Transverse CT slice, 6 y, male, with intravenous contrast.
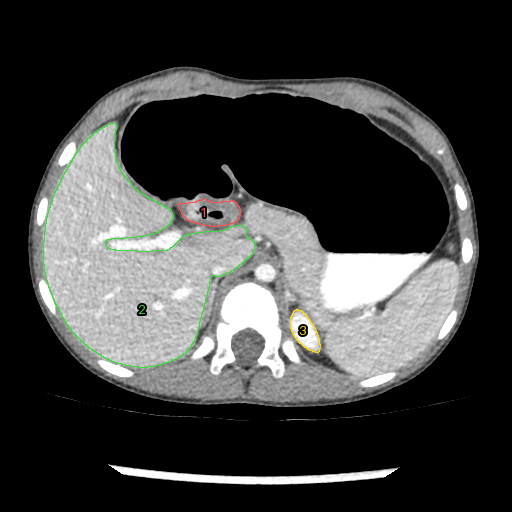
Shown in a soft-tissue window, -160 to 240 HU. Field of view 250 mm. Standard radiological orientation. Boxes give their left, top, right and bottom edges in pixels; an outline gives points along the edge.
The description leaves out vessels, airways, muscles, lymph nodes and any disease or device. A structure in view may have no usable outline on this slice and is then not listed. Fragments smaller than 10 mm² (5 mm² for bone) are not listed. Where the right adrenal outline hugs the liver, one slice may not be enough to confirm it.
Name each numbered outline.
1: duodenum
2: liver
3: left kidney
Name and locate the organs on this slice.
| Organ or tissue | Where |
|---|---|
| Liver | outline (110, 123) (116, 124) (114, 151) (122, 173) (141, 193) (169, 208) (173, 217) (156, 233) (108, 239) (105, 243) (109, 248) (166, 250) (186, 234) (218, 231) (235, 225) (244, 226) (246, 235) (255, 245) (252, 254) (236, 268) (210, 278) (197, 334) (189, 349) (181, 356) (155, 366) (117, 363) (84, 344) (60, 314) (44, 272) (44, 230) (54, 192) (80, 146) (94, 132); area 65.3 cm² |
| Stomach | outline (268, 90) (318, 97) (364, 113) (417, 150) (445, 185) (451, 205) (451, 220) (445, 236) (436, 251) (382, 301) (344, 313) (322, 309) (317, 290) (323, 259) (312, 229) (299, 215) (259, 201) (237, 185) (229, 197) (221, 200) (200, 197) (171, 203) (160, 201) (138, 187) (122, 168) (118, 137) (128, 116) (141, 103) (196, 92) (234, 96); area 98.9 cm² |
| Duodenum | left=178, top=199, right=240, bottom=226; area 3.2 cm² |
| Right adrenal | outline (215, 278) (217, 279) (217, 282) (212, 298) (211, 313) (206, 323) (202, 326) (208, 306) (212, 284) |
| Vertebral canal | left=231, top=328, right=263, bottom=361 |
| Pancreas | outline (250, 204) (297, 216) (309, 227) (321, 257) (315, 301) (322, 311) (333, 318) (325, 330) (322, 331) (318, 327) (310, 311) (287, 280) (282, 256) (276, 245) (265, 234) (252, 229) (246, 223) (245, 212); area 9.9 cm² |
| Left adrenal | left=284, top=288, right=295, bottom=318 |
| Left kidney | left=290, top=309, right=320, bottom=352; area 2.0 cm² |
| Spleen | outline (442, 258) (451, 260) (457, 268) (456, 294) (441, 326) (416, 355) (396, 367) (368, 375) (350, 373) (328, 355) (325, 335) (334, 323) (379, 315) (416, 274); left=447, top=243, right=455, bottom=253; area 19.7 cm² |
| Bone | left=37, top=198, right=48, bottom=224; left=39, top=280, right=55, bottom=313; left=58, top=142, right=75, bottom=165; left=98, top=360, right=132, bottom=376; left=192, top=337, right=213, bottom=358; outline (244, 283) (256, 284) (267, 290) (273, 297) (278, 315) (277, 326) (280, 330) (277, 355) (283, 363) (281, 376) (274, 375) (269, 366) (258, 362) (265, 346) (265, 338) (257, 330) (248, 326) (238, 330) (231, 337) (230, 347) (234, 360) (224, 364) (217, 373) (211, 371) (212, 360) (218, 349) (217, 328) (220, 323) (226, 323) (221, 315) (222, 304) (231, 290); left=283, top=340, right=298, bottom=362; left=361, top=372, right=394, bottom=386; left=438, top=311, right=456, bottom=338; left=455, top=184, right=467, bottom=209; left=461, top=238, right=472, bottom=262 |
| Body surface (skin) | outline (176, 67) (201, 68) (262, 82) (344, 77) (369, 80) (397, 93) (438, 126) (451, 145) (471, 192) (478, 254) (463, 317) (447, 345) (426, 368) (380, 394) (338, 405) (191, 405) (145, 397) (110, 383) (87, 369) (66, 349) (38, 303) (30, 274) (28, 233) (40, 181) (60, 142) (95, 102) (122, 84) |